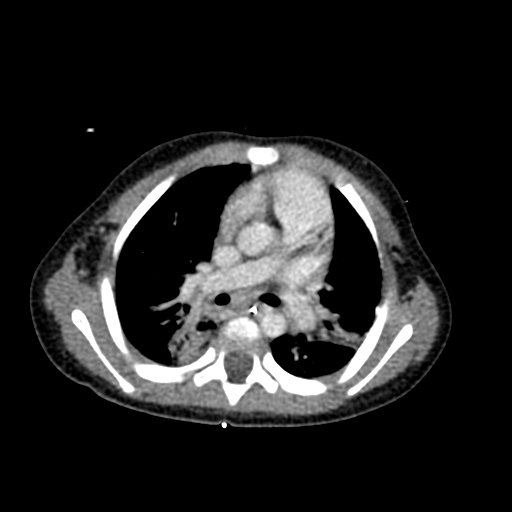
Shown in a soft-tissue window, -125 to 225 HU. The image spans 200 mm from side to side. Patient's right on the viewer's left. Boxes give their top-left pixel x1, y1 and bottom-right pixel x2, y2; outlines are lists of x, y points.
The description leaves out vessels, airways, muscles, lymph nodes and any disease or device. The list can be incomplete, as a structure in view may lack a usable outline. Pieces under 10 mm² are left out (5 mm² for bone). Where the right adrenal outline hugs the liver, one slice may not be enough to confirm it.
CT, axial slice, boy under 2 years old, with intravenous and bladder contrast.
Structures:
Right lung at outline [231, 164, 246, 166, 247, 173, 223, 202, 209, 256, 196, 261, 189, 259, 190, 267, 176, 273, 181, 280, 177, 294, 148, 307, 155, 314, 178, 306, 161, 322, 162, 325, 170, 322, 174, 325, 163, 344, 166, 357, 149, 357, 130, 340, 120, 319, 117, 275, 122, 250, 144, 216, 175, 184, 198, 170]. Heart at outline [278, 164, 311, 170, 327, 185, 334, 238, 321, 286, 315, 291, 297, 293, 270, 285, 231, 291, 213, 289, 209, 284, 210, 266, 228, 197, 254, 176]. Spinal canal: x1=223 y1=349 x2=253 y2=379. Esophagus at x1=238 y1=299 x2=263 y2=320. The left lung is at x1=271 y1=335 x2=353 y2=375; outline [334, 190, 347, 200, 364, 223, 379, 261, 379, 299, 370, 325, 362, 332, 346, 329, 342, 325, 340, 314, 332, 310, 320, 295, 322, 290, 329, 291, 332, 288, 326, 276, 336, 236, 330, 195]. Bones at outline [75, 309, 78, 309, 86, 317, 92, 335, 100, 352, 114, 370, 133, 387, 132, 391, 127, 392, 123, 389, 117, 378, 103, 362, 89, 342, 89, 340, 72, 321, 71, 316, 72, 312]; outline [105, 279, 107, 279, 109, 283, 113, 296, 121, 336, 127, 351, 126, 353, 124, 353, 117, 346, 112, 338, 104, 315, 101, 285]; outline [170, 178, 172, 179, 166, 189, 136, 222, 125, 237, 117, 252, 114, 252, 114, 245, 116, 239, 128, 218, 158, 185]; outline [211, 347, 215, 352, 214, 358, 210, 362, 201, 367, 184, 372, 181, 375, 181, 380, 179, 381, 155, 382, 139, 375, 135, 368, 137, 364, 155, 364, 167, 368, 181, 368, 183, 366, 189, 365, 197, 361]; outline [220, 352, 223, 352, 223, 369, 227, 376, 225, 380, 229, 384, 241, 385, 246, 383, 246, 378, 254, 366, 254, 356, 257, 356, 261, 368, 276, 381, 263, 364, 264, 356, 269, 353, 284, 371, 298, 378, 315, 380, 324, 385, 325, 389, 321, 393, 314, 395, 301, 395, 289, 392, 278, 384, 273, 392, 269, 392, 258, 381, 255, 381, 232, 404, 226, 395, 220, 379, 210, 379, 199, 386, 194, 381, 196, 374, 215, 363]; x1=227 y1=318 x2=257 y2=338; x1=248 y1=148 x2=277 y2=164; outline [346, 184, 351, 185, 365, 206, 373, 223, 375, 229, 375, 237, 377, 240, 374, 238, 372, 232, 364, 219, 340, 190, 339, 186, 341, 187]; outline [384, 305, 387, 307, 386, 318, 383, 323, 378, 340, 371, 353, 359, 369, 351, 377, 341, 382, 339, 380, 340, 378, 376, 321, 378, 316, 376, 309, 381, 308]; outline [407, 324, 409, 324, 412, 327, 412, 333, 409, 338, 388, 358, 363, 386, 355, 393, 350, 395, 348, 391, 373, 370, 380, 362, 401, 329]. Skin surface at outline [199, 131, 322, 137, 356, 150, 388, 176, 404, 202, 421, 245, 442, 280, 450, 304, 450, 327, 445, 344, 432, 367, 413, 388, 375, 410, 322, 425, 224, 426, 189, 423, 126, 408, 67, 377, 49, 359, 36, 334, 31, 315, 31, 284, 41, 260, 65, 228, 134, 159, 166, 141].